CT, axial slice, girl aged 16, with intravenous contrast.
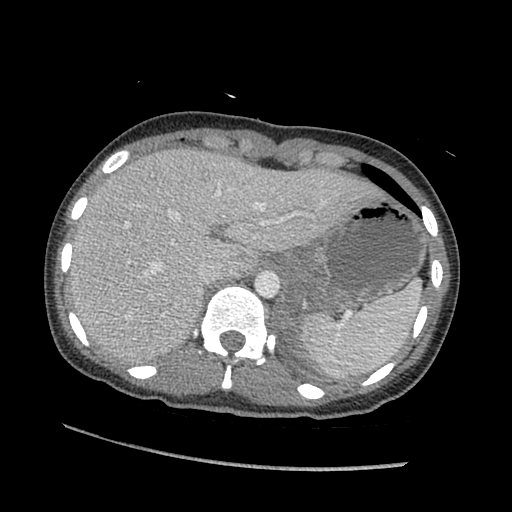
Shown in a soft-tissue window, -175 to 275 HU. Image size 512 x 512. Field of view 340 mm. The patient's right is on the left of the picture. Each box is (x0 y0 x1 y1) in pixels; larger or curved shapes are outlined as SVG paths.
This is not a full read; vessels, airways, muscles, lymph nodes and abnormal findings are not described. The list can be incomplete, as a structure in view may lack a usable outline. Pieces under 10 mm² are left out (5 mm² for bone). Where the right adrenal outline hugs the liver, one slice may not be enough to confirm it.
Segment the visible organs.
The vertebral canal is at outline M224 331H236L241 333L245 337V342L242 347L234 351H229L224 348L219 340L220 334Z. Left lung: outline M367 166L376 168L384 174H386L410 198L416 208L414 210L405 205L381 185L373 181L365 170V167Z. Liver at outline M172 149L231 156L269 171L324 169L368 182L379 189L385 199L371 198L355 204L332 226L305 243L282 251L261 252L257 267L246 277L208 284L204 288L197 319L179 346L140 363H122L97 346L77 314L70 281L74 237L90 199L104 182L139 158Z. Spleen at outline M415 277H419L422 284L415 316L404 342L389 359L366 373L347 379L331 378L318 367L298 334L305 316L325 312L340 320L345 319L375 300L400 291Z. Stomach at outline M373 200L391 202L417 222L425 237L424 257L417 271L403 284L361 304L344 306L326 293L316 277L314 251L320 240L351 211Z. Bone: outline M67 243L71 245L70 264L68 268L65 271H63L61 268V252L63 247Z; outline M71 312L78 319L85 332L86 339L88 342L87 345L80 340L70 324L69 315Z; outline M83 197L87 199L86 206L82 214L78 218L74 219L71 216V211L74 204L80 198Z; outline M122 151L128 153L125 161L113 171L108 173L104 172L102 168L107 160L114 154Z; outline M144 365L153 366L156 370L155 373L147 378H137L130 374L128 371L133 367Z; (194 331 196 334); outline M227 287H239L249 291L263 307L266 334L273 335L275 343L272 350L264 352L262 356L264 361L260 364L254 358L235 355L245 343V336L235 329H228L219 335V341L227 352L226 355L211 352L204 346L201 326L208 304L220 290Z; (222 366 231 388); outline M305 383L311 384L319 388L323 392V394L320 397L314 399L304 397L297 389L300 385Z; outline M388 363H392L393 366L385 376L371 384H362L375 371Z; outline M423 306H425L427 310L426 318L420 332L414 337L413 325L420 309Z; outline M423 206L426 207L432 213L436 221L437 233L435 235H432L427 230L423 222Z; outline M434 260H437L442 267V278L437 287L432 283L431 280V265Z. Body surface (skin): outline M186 111L216 112L284 126H315L360 134L395 149L426 178L453 229L459 255V287L451 322L435 358L423 376L405 393L367 413L350 417L251 419L210 411L175 409L157 401L136 399L86 377L62 356L52 337L44 299L46 245L62 200L92 159L120 134L149 118Z.